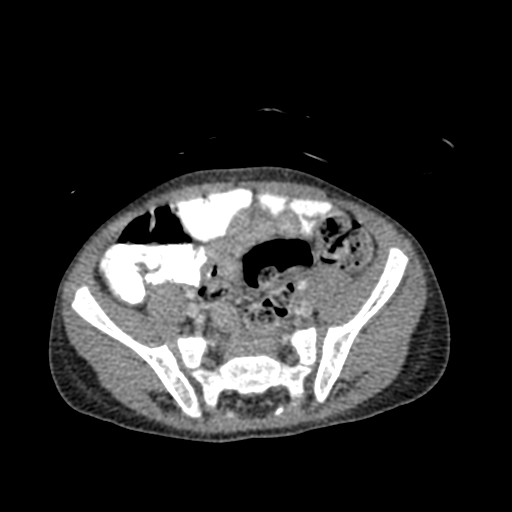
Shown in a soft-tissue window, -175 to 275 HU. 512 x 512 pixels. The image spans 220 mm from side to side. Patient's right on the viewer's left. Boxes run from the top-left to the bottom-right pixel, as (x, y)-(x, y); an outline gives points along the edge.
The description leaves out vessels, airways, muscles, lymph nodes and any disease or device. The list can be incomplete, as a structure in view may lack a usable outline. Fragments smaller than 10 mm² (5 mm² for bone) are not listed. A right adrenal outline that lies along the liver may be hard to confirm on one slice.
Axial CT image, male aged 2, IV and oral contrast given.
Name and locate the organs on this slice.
Large intestine: outline (166, 201) (174, 204) (189, 234) (206, 244) (209, 261) (239, 258) (254, 245) (271, 238) (310, 241) (320, 219) (336, 209) (349, 213) (367, 228) (374, 243) (373, 259) (365, 270) (352, 276) (330, 267) (311, 270) (297, 284) (294, 322) (289, 327) (274, 331) (250, 329) (232, 303) (206, 303) (196, 296) (194, 287) (178, 280) (149, 283) (145, 300) (139, 307) (125, 305) (104, 283) (98, 271) (98, 261) (129, 220)
Small intestine: outline (232, 189) (285, 194) (334, 206) (315, 220) (309, 239) (275, 234) (251, 243) (239, 255) (210, 257) (209, 243) (188, 229) (176, 205)
Bones: outline (83, 286) (87, 287) (109, 319) (132, 339) (148, 347) (167, 346) (176, 360) (178, 369) (193, 389) (200, 414) (198, 416) (189, 415) (182, 409) (153, 368) (140, 355) (129, 346) (91, 324) (72, 307) (76, 291); (177, 336)-(206, 368); outline (312, 327) (316, 332) (315, 359) (308, 366) (310, 371) (302, 379) (303, 390) (299, 395) (293, 396) (288, 387) (280, 383) (270, 385) (260, 392) (243, 393) (237, 389) (224, 388) (217, 394) (214, 405) (206, 402) (203, 385) (193, 372) (202, 370) (219, 374) (219, 369) (224, 364) (233, 358) (243, 356) (264, 355) (281, 366) (289, 368) (302, 365) (291, 337) (298, 330); outline (391, 248) (397, 248) (407, 258) (401, 278) (387, 300) (359, 329) (339, 375) (324, 399) (319, 401) (314, 386) (327, 331) (330, 327) (342, 326) (347, 323) (362, 308) (384, 271)
Skin surface: outline (252, 166) (292, 168) (318, 176) (381, 210) (414, 237) (433, 269) (449, 322) (449, 354) (438, 380) (416, 399) (364, 419) (294, 435) (228, 442) (194, 441) (135, 431) (75, 409) (64, 399) (54, 382) (49, 363) (49, 334) (58, 288) (76, 253) (102, 224) (173, 177) (205, 169)